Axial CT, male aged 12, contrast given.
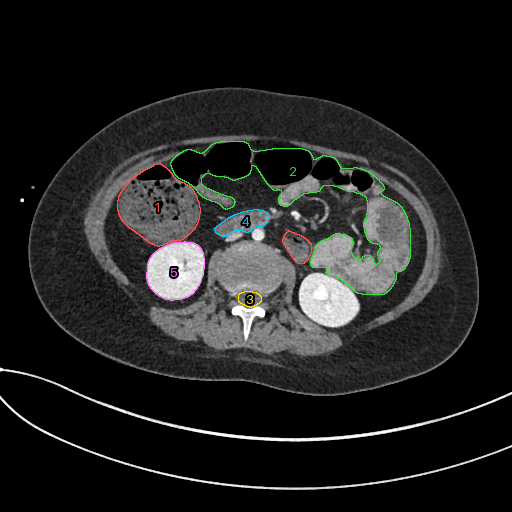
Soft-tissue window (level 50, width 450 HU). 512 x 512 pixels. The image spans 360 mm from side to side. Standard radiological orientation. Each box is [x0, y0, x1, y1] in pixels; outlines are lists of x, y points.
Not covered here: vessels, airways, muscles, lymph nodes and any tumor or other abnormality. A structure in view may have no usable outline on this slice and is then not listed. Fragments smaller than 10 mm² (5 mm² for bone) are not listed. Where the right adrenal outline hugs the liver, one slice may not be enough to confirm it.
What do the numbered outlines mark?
1: large intestine
2: small intestine
3: spinal canal
4: duodenum
5: right kidney
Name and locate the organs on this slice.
[{"structure": "large intestine", "location": ["outline 157,163 165,166 176,179 193,189 200,207 198,222 186,237 159,246 148,242 129,228 121,220 117,210 118,196 124,186 134,176", "[282, 230, 312, 263]"]},
{"structure": "right kidney", "location": ["outline 184,241 193,242 201,248 204,257 203,275 199,285 189,296 181,299 165,299 155,293 148,285 146,278 147,263 151,255 159,248 170,243"]},
{"structure": "small intestine", "location": ["outline 220,141 244,141 254,151 302,148 308,150 314,159 322,155 331,156 342,168 361,168 379,179 384,186 381,193 402,207 410,228 410,258 405,268 396,273 391,288 384,294 357,293 336,276 326,273 325,267 310,265 315,245 335,233 352,238 350,250 357,259 370,255 376,264 380,260 377,255 379,245 370,242 364,232 367,201 363,195 324,185 319,191 304,193 283,206 278,202 281,191 273,190 252,165 248,175 235,180 209,173 201,178 201,183 207,188 234,199 234,205 225,209 202,197 174,174 170,162 177,154 186,149 201,153"]},
{"structure": "duodenum", "location": ["outline 253,209 263,210 269,214 269,217 263,226 256,226 248,232 234,230 226,236 221,236 215,232 214,228 228,217 243,211"]},
{"structure": "spinal canal", "location": ["[238, 291, 261, 307]"]},
{"structure": "left kidney", "location": ["outline 311,273 322,273 330,276 346,286 356,296 359,302 359,310 350,322 341,327 328,327 315,322 304,313 299,303 299,288 303,279"]},
{"structure": "skeleton", "location": ["outline 237,305 241,305 245,308 250,309 257,306 264,310 264,314 262,317 258,315 255,315 253,317 249,326 249,332 247,334 247,337 244,336 244,320 240,315 235,315 232,313 232,308"]},
{"structure": "outer skin contour", "location": ["outline 225,87 308,96 348,106 399,134 435,166 453,192 465,218 475,253 479,284 477,310 471,328 449,358 429,371 382,387 344,395 309,395 251,381 182,379 133,369 90,350 49,315 32,281 28,243 36,208 56,173 85,142 121,116 179,94"]}]